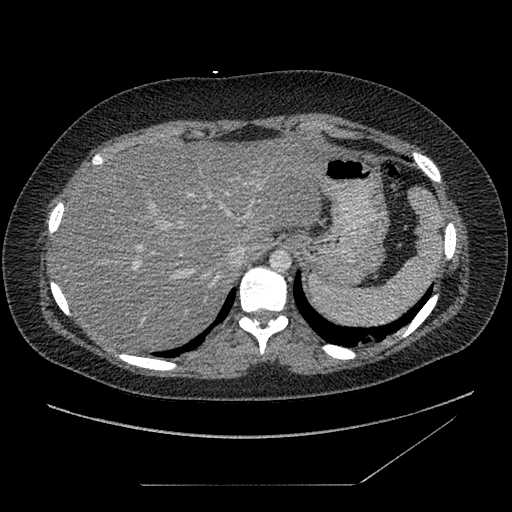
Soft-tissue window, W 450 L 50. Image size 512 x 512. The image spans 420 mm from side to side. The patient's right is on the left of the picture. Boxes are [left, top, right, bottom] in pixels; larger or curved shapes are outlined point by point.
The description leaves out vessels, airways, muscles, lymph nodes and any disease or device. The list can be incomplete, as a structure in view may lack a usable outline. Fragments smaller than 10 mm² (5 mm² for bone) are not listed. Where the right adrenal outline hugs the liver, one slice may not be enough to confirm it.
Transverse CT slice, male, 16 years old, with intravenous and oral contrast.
On this slice:
| Structure | Location |
|---|---|
| Spinal canal | [255, 309, 270, 326] |
| Right lung | outline 199,335 203,335 203,340 196,347 184,350 173,357 167,357 163,355 165,352 176,350 183,347; outline 232,291 235,294 233,303 227,314 220,321 218,321 218,314 228,295; about 3.6 cm² on this slice |
| Left lung | outline 297,277 299,278 301,290 308,304 328,322 342,328 362,328 367,331 369,328 385,326 401,318 422,299 424,298 425,301 410,320 394,331 387,333 381,340 376,339 368,332 364,340 361,339 355,345 347,346 327,341 320,336 303,317 294,299 294,281; about 13.5 cm² on this slice |
| Esophagus | [271, 231, 284, 244]; about 1.0 cm² on this slice |
| Liver | outline 302,127 313,128 327,139 319,176 316,221 311,225 272,229 266,248 240,269 217,312 199,332 173,347 137,352 105,345 84,328 56,279 51,250 66,202 87,174 122,149 154,137 179,136 185,142 258,141 276,138; about 277.3 cm² on this slice |
| Spleen | outline 416,185 426,187 433,194 442,221 441,256 427,288 404,313 379,325 347,326 323,315 306,293 305,277 308,273 313,272 340,286 372,287 387,280 412,257 417,244 418,216 410,204 408,192; about 47.3 cm² on this slice |
| Stomach | outline 348,150 367,152 377,159 389,215 383,241 386,257 358,284 328,279 304,261 307,247 326,233 330,223 331,206 322,192 328,163 335,154; about 53.7 cm² on this slice |
| Large intestine | [382, 158, 405, 192]; about 3.9 cm² on this slice |
| Skeleton | outline 59,204 63,206 61,218 56,229 54,231 51,231 48,223 50,216 53,210; outline 53,283 60,289 67,302 68,310 66,313 59,306 54,298 52,293; [93, 156, 101, 163]; outline 123,354 142,358 162,360 170,362 174,366 170,369 163,370 141,367 123,360 121,357; [240, 268, 285, 311]; outline 280,316 284,316 287,319 287,324 282,329 274,332 267,339 263,352 260,351 260,345 257,338 240,325 240,320 242,318 248,318 252,321 257,321 258,327 264,329 268,326 271,320 274,320; [324, 345, 353, 359]; outline 434,296 437,298 430,312 413,331 405,335 404,333 416,315 424,305; outline 414,154 418,154 427,158 437,169 439,173 439,179 432,179 418,165 414,158; [444, 224, 455, 257] |
| Outer skin contour | outline 278,70 337,72 397,90 428,108 470,148 495,187 509,237 509,262 503,287 483,330 460,351 381,385 340,395 268,403 209,403 140,397 101,385 58,367 41,356 22,336 10,312 1,280 1,243 24,185 51,146 85,112 125,90 172,78 241,76 |